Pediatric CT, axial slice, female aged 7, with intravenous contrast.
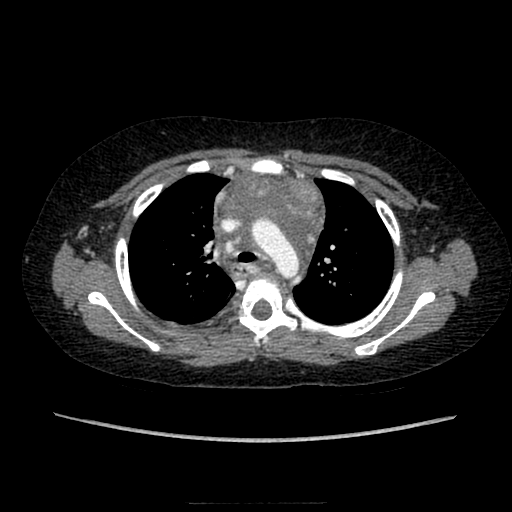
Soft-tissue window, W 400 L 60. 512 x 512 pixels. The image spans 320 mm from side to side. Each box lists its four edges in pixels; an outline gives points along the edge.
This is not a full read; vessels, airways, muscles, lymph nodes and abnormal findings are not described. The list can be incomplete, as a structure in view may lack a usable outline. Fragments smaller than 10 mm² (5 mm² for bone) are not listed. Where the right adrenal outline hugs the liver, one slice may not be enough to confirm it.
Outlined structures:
| Label | Position |
|---|---|
| Vertebral canal | left=253, top=301, right=271, bottom=319 |
| Right lung | outline (192, 174) (211, 174) (226, 180) (213, 199) (213, 236) (203, 245) (202, 255) (207, 264) (215, 264) (225, 273) (234, 290) (225, 304) (210, 317) (193, 323) (180, 323) (156, 315) (141, 301) (130, 275) (128, 246) (141, 214) (167, 188); area 42.9 cm² |
| Left lung | outline (317, 180) (341, 182) (353, 188) (375, 210) (391, 240) (393, 268) (387, 289) (370, 311) (352, 321) (323, 323) (308, 316) (294, 298) (294, 288) (308, 274) (326, 220) (326, 204); area 36.8 cm² |
| Esophagus | left=230, top=264, right=256, bottom=277; area 1.1 cm² |
| Bone | outline (94, 291) (99, 292) (104, 296) (113, 310) (125, 324) (140, 336) (156, 344) (159, 348) (157, 350) (153, 350) (142, 339) (127, 330) (106, 307) (99, 304) (91, 303) (88, 299) (88, 295); outline (120, 240) (123, 240) (125, 242) (127, 251) (129, 285) (132, 293) (133, 303) (128, 299) (124, 293) (117, 276) (115, 252) (116, 246); outline (157, 185) (161, 185) (161, 189) (158, 194) (137, 215) (135, 215) (133, 209) (138, 198) (146, 190); left=188, top=161, right=209, bottom=171; outline (255, 280) (259, 280) (263, 284) (275, 285) (281, 297) (281, 309) (283, 313) (294, 319) (296, 322) (294, 329) (286, 325) (279, 325) (271, 329) (263, 337) (259, 337) (256, 341) (256, 334) (241, 323) (241, 317) (248, 317) (241, 307) (243, 296) (250, 283) with a hole (262, 297) (270, 303) (272, 307) (272, 314) (266, 320) (254, 319) (249, 315) (249, 312) (254, 303); left=252, top=160, right=281, bottom=173; outline (289, 299) (292, 301) (304, 318) (318, 325) (315, 329) (306, 328) (302, 326) (302, 318) (286, 307) (286, 303); outline (323, 170) (333, 170) (336, 172) (343, 172) (345, 174) (348, 174) (353, 180) (353, 183) (328, 178) (322, 174) (321, 172); outline (398, 274) (401, 274) (401, 283) (396, 298) (384, 316) (373, 327) (362, 334) (353, 337) (340, 337) (330, 331) (330, 328) (345, 326) (357, 322) (369, 315) (381, 303) (390, 289) (395, 277); outline (430, 291) (434, 294) (434, 299) (423, 305) (406, 324) (379, 343) (376, 350) (373, 353) (356, 353) (355, 349) (358, 346) (381, 338) (397, 327) (408, 316) (416, 300) (424, 292); outline (378, 200) (384, 203) (393, 214) (399, 231) (399, 240) (397, 243) (377, 210) (376, 201) |
| Body surface (skin) | outline (187, 115) (262, 122) (359, 118) (391, 126) (425, 142) (457, 168) (510, 243) (510, 297) (502, 312) (475, 344) (451, 360) (403, 379) (357, 387) (303, 386) (281, 390) (170, 387) (115, 377) (74, 360) (43, 329) (26, 298) (21, 262) (30, 231) (58, 177) (86, 150) (139, 122) |